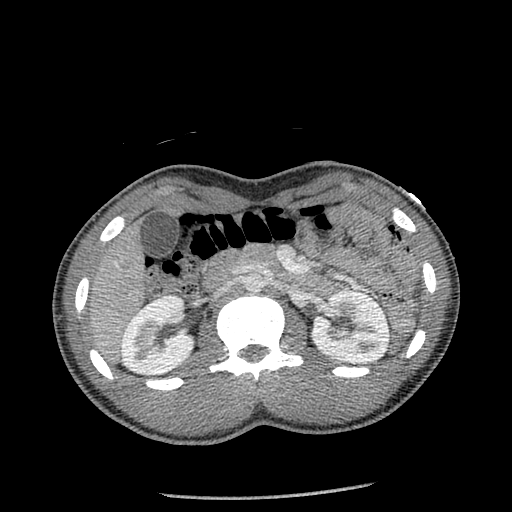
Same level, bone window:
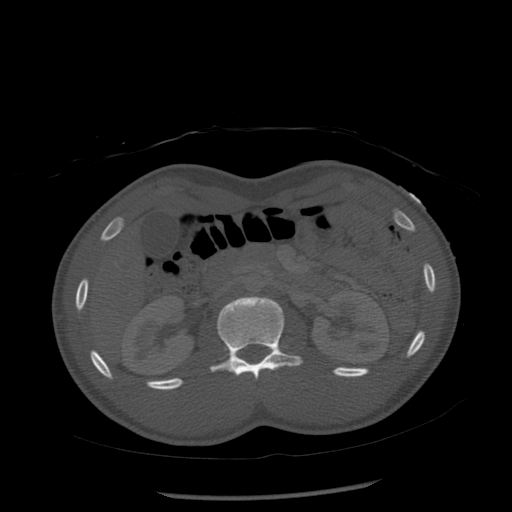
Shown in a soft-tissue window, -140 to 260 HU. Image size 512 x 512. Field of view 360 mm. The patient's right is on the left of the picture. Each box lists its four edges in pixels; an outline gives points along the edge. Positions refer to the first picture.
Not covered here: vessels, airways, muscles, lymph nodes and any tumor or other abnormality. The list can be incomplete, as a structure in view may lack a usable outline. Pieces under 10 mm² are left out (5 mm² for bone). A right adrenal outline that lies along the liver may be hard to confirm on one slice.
CT, axial slice, boy, 15 years old.
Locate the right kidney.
Outline (170, 295) (183, 300) (185, 312) (179, 322) (168, 324) (165, 330) (169, 334) (181, 331) (192, 334) (194, 344) (191, 353) (166, 373) (158, 375) (134, 373) (127, 369) (121, 358) (121, 343) (126, 327) (144, 306).
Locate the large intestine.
Outline (264, 207) (282, 207) (293, 215) (298, 227) (293, 240) (256, 241) (240, 248) (228, 247) (216, 251) (198, 264) (199, 293) (195, 299) (165, 293) (144, 301) (144, 259) (161, 259) (171, 254) (180, 243) (186, 220); outline (317, 204) (324, 204) (328, 208) (331, 213) (333, 221) (333, 232) (324, 238) (316, 236) (307, 226) (298, 212) (302, 208) (306, 208); outline (391, 332) (396, 333) (406, 341) (401, 349) (392, 356) (390, 356) (388, 353) (390, 348).
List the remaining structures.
Spinal canal: outline (251, 345) (259, 345) (264, 347) (266, 350) (265, 354) (258, 361) (251, 362) (244, 358) (241, 354) (243, 349)
Liver: outline (134, 221) (135, 241) (142, 255) (143, 299) (123, 327) (116, 364) (106, 360) (94, 342) (91, 295) (96, 273) (108, 247)
Gallbladder: outline (158, 209) (169, 212) (176, 219) (178, 224) (178, 237) (174, 247) (168, 253) (162, 256) (152, 256) (147, 254) (141, 248) (138, 240) (138, 228) (142, 218) (147, 213)
Pancreas: outline (253, 244) (269, 244) (273, 246) (275, 248) (274, 262) (270, 264) (262, 264) (248, 263) (244, 261) (241, 257) (242, 250) (246, 246)
Duodenum: outline (227, 249) (232, 249) (237, 252) (234, 261) (215, 268) (207, 266) (206, 261) (208, 259)
Small intestine: left=179, top=212, right=196, bottom=224; outline (281, 270) (294, 275) (317, 273) (331, 278) (343, 285) (325, 298) (322, 298) (286, 281) (279, 274) (279, 271); outline (345, 201) (354, 202) (386, 219) (401, 234) (415, 256) (419, 284) (416, 320) (409, 335) (390, 325) (384, 307) (361, 281) (295, 247) (301, 223) (319, 240) (334, 236) (338, 226) (333, 207)
Left kidney: outline (341, 291) (365, 293) (383, 310) (389, 329) (389, 342) (385, 353) (377, 360) (369, 363) (341, 361) (325, 354) (314, 344) (311, 334) (315, 318) (326, 319) (329, 316) (325, 310) (326, 301)
Bones: outline (83, 279) (85, 279) (88, 284) (87, 298) (82, 308) (79, 309) (76, 306) (76, 290) (79, 283); outline (93, 350) (101, 356) (108, 366) (112, 375) (110, 378) (106, 377) (99, 372) (93, 364) (90, 358) (90, 353); outline (117, 217) (120, 217) (123, 220) (122, 228) (112, 238) (108, 240) (103, 240) (101, 238) (102, 232) (106, 226); outline (168, 378) (179, 378) (182, 380) (182, 383) (178, 387) (169, 390) (154, 389) (147, 385) (147, 382) (149, 380) (163, 380); outline (244, 296) (265, 296) (279, 304) (283, 311) (283, 329) (279, 338) (281, 350) (299, 356) (302, 360) (300, 364) (285, 365) (272, 370) (264, 369) (256, 378) (250, 372) (237, 375) (226, 369) (215, 371) (210, 369) (211, 366) (228, 358) (225, 344) (218, 334) (218, 315) (227, 303) with a hole (250, 343) (264, 345) (269, 352) (257, 362) (248, 362) (238, 353); outline (338, 366) (366, 368) (367, 372) (357, 377) (342, 377) (336, 375) (333, 371); outline (396, 209) (403, 212) (411, 220) (414, 225) (414, 229) (412, 231) (409, 231) (401, 227) (395, 222) (394, 211); outline (418, 331) (422, 331) (425, 334) (424, 341) (416, 352) (408, 356) (406, 352); outline (425, 264) (430, 265) (435, 274) (435, 288) (432, 291) (428, 290) (424, 281) (423, 267)
Skin surface: outline (320, 161) (359, 166) (403, 188) (423, 205) (449, 245) (459, 279) (457, 320) (447, 349) (422, 385) (390, 414) (356, 429) (314, 434) (262, 425) (210, 445) (174, 445) (156, 441) (103, 413) (70, 374) (58, 346) (52, 317) (52, 296) (60, 262) (87, 220) (129, 184) (165, 166) (193, 164) (244, 178) (261, 178)